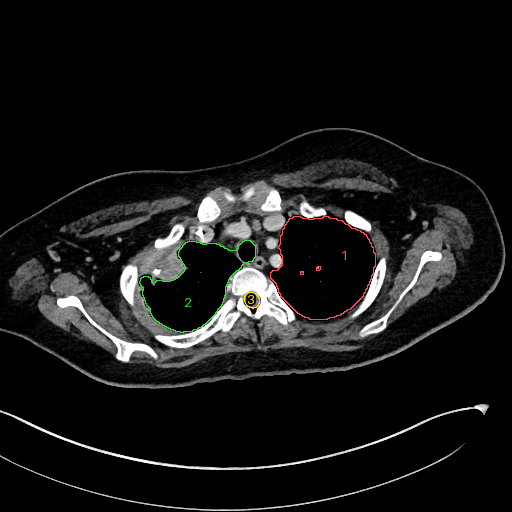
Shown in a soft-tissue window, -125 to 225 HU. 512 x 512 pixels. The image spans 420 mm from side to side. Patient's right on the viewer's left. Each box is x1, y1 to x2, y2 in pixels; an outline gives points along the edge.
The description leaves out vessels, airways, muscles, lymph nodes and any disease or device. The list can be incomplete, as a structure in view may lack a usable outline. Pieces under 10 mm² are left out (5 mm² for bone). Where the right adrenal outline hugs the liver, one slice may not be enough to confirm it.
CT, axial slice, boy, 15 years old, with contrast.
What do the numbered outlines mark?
1: left lung
2: right lung
3: spinal canal
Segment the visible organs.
- Right lung: outline [189, 240, 203, 244, 216, 243, 229, 250, 235, 250, 242, 241, 250, 240, 255, 245, 255, 257, 252, 261, 244, 262, 229, 278, 223, 302, 215, 314, 201, 327, 180, 332, 162, 325, 152, 317, 139, 281, 143, 276, 150, 277, 153, 282, 176, 278, 185, 268, 178, 251]; about 40.3 cm² on this slice
- Spinal canal: x1=243 y1=292 x2=259 y2=308
- Esophagus: x1=254 y1=256 x2=265 y2=269
- Left lung: outline [293, 216, 309, 219, 328, 216, 342, 220, 366, 234, 373, 247, 375, 266, 369, 284, 363, 296, 340, 315, 327, 319, 302, 316, 280, 296, 270, 278, 270, 272, 282, 264, 278, 248, 280, 235]; about 55.9 cm² on this slice
- Skeleton: outline [72, 295, 80, 301, 85, 312, 102, 329, 125, 342, 132, 344, 144, 344, 148, 346, 154, 352, 155, 356, 154, 357, 146, 351, 135, 349, 131, 352, 127, 360, 119, 359, 117, 357, 118, 348, 113, 340, 91, 323, 79, 308, 71, 305, 60, 307, 57, 304, 58, 299, 66, 298]; x1=121 y1=266 x2=137 y2=303; outline [175, 226, 181, 226, 183, 229, 179, 238, 168, 245, 156, 247, 156, 240, 164, 240, 167, 238]; outline [229, 300, 232, 302, 232, 306, 227, 312, 229, 314, 239, 314, 229, 329, 225, 331, 220, 328, 201, 341, 187, 347, 171, 346, 160, 341, 156, 337, 159, 335, 180, 336, 189, 334, 202, 328]; x1=198 y1=197 x2=219 y2=222; outline [245, 268, 252, 268, 263, 275, 266, 280, 266, 290, 270, 284, 274, 286, 279, 297, 292, 312, 293, 319, 284, 324, 275, 317, 267, 314, 263, 314, 258, 318, 255, 316, 256, 310, 261, 301, 259, 295, 254, 290, 249, 290, 242, 294, 236, 294, 232, 291, 233, 277]; x1=237 y1=298 x2=250 y2=315; x1=262 y1=191 x2=280 y2=210; outline [305, 203, 315, 211, 322, 209, 325, 213, 313, 215, 310, 217, 306, 216, 302, 213, 301, 210, 302, 206]; outline [347, 212, 351, 212, 362, 218, 369, 224, 370, 228, 365, 229, 349, 223, 345, 218, 345, 214]; outline [382, 259, 385, 263, 385, 271, 379, 290, 371, 303, 365, 309, 354, 315, 366, 298, 376, 268]; outline [426, 251, 439, 252, 441, 254, 441, 257, 438, 260, 428, 260, 423, 264, 414, 284, 402, 296, 394, 309, 389, 313, 385, 321, 385, 326, 379, 331, 370, 333, 362, 337, 359, 334, 360, 331, 369, 324, 382, 318, 411, 283, 418, 270, 421, 256]
- Outer skin contour: outline [322, 128, 351, 128, 374, 134, 421, 158, 463, 174, 483, 191, 501, 231, 505, 260, 497, 284, 479, 305, 406, 349, 359, 367, 342, 371, 222, 379, 164, 388, 119, 387, 103, 383, 31, 342, 0, 330, 1, 232, 77, 188, 112, 174, 134, 170, 196, 170, 230, 164]